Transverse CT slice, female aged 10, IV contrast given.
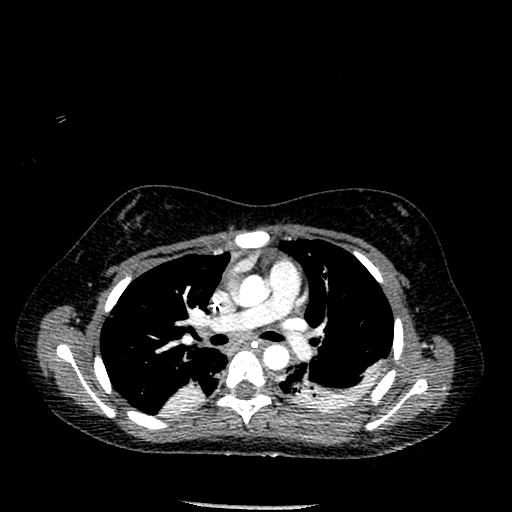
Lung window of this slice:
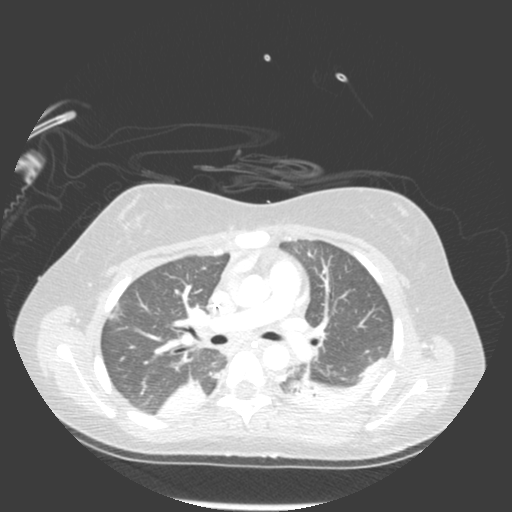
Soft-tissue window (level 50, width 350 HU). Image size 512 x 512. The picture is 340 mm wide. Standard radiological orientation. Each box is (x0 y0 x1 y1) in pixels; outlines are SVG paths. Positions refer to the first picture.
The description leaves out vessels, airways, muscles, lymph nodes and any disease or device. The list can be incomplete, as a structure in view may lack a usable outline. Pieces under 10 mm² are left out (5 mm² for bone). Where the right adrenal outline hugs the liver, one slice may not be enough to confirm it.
Outlined structures:
- Right breast: outline M145 185L176 186L233 201L237 205V218L226 229L152 247L96 273L77 271L72 255L82 235L122 194Z
- Right lung: outline M225 253L229 259L207 304L204 307L190 306L188 294L191 287L186 285L181 294L186 316L173 323L184 331L155 349L156 354L181 346L190 350H217L226 363L211 376L216 381L215 387L206 393L199 382L190 377L154 413L134 406L115 388L108 375L100 349L104 323L114 316L113 312L127 287L149 270L189 255L219 256Z with a hole M185 351L188 353L189 360L182 362L181 358Z; (211 334 226 344)
- Heart: outline M266 248L286 253L301 266L308 285L306 302L296 316L281 325L247 333L228 331L216 321L212 312L214 292L227 266L235 258Z
- Spinal canal: outline M241 382L251 383L255 387L256 394L253 397L246 399L237 397L235 394V388Z
- Esophagus: (245 336 263 351)
- Left lung: (264 332 280 340); outline M298 240H322L349 253L371 275L389 305L393 319L389 351L366 366L352 385H327L310 378V365L318 359L319 349L326 338L328 305L324 304L323 317L317 325L312 326L306 320L310 301L308 276L301 263L280 247L283 242Z with a hole M324 265L328 267L330 285L327 294L320 277Z
- Left breast: outline M342 188L390 192L413 204L429 221L441 245L446 263L442 280L431 287L420 288L369 241L301 223L291 217L290 206L296 199Z
- Bones: outline M61 344H64L68 347L75 362V365L89 389L103 404L113 410L115 413L112 416L107 415L87 392V390L80 381L76 369L68 361L61 358L57 354L56 350L58 346Z; outline M96 358H99L101 360L105 368L110 384L109 392H107L102 387L96 377L94 371V362Z; outline M125 278H129V282L119 295L116 302L110 309L106 310L105 304L108 296L117 284Z; outline M133 411L153 417L162 423L164 427L158 429H150L139 425L133 421L128 414Z; outline M227 395H231L235 398L244 400L255 398L257 395H265L270 399V402L255 411L246 423L243 420L242 416L233 408L226 405L222 406L218 403L221 398Z; outline M241 351L249 352L257 362L259 375L262 382L260 386H257L247 378L240 380L233 387H229L226 383L230 363L234 357Z; outline M258 231L264 232L268 235L267 241L262 245L258 247H241L236 243L237 236L245 233Z; outline M355 252L364 256L373 264L381 275L380 281L360 261L355 255Z; outline M420 379H423L427 384V387L424 391L414 393L407 397L391 415L377 426L371 429H369L366 426L369 423L385 416L402 400L413 387L414 384Z; outline M390 373L393 377V381L387 391L376 402L373 399L374 391L381 381Z; outline M397 320L400 321L403 331V345L401 353L398 357L393 346L394 325Z
- Skin surface: outline M149 184L180 186L249 204H272L341 188L383 190L411 202L424 214L437 235L481 346V374L464 403L434 435L395 453L370 459L138 453L101 442L63 421L39 391L22 359L16 342L18 318L40 279L96 218L123 193Z